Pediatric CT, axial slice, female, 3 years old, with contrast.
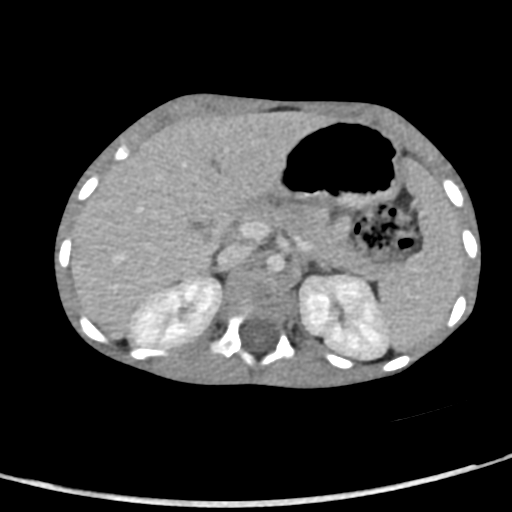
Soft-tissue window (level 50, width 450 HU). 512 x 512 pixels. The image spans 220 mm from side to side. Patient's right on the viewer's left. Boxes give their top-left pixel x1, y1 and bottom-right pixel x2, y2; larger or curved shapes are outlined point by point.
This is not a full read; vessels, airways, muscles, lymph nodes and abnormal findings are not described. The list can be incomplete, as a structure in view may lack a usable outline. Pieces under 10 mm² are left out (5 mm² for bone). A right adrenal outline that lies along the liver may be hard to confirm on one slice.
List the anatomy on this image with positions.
| Organ or tissue | Where |
|---|---|
| Spinal canal | outline [253, 319, 266, 320, 274, 327, 276, 332, 276, 340, 271, 346, 262, 349, 257, 349, 248, 346, 242, 341, 240, 336, 240, 330, 245, 323] |
| Liver | outline [276, 112, 305, 112, 335, 119, 315, 125, 289, 144, 275, 178, 265, 191, 241, 207, 225, 209, 208, 220, 189, 221, 192, 229, 207, 243, 211, 255, 207, 273, 187, 277, 147, 293, 131, 309, 121, 337, 111, 337, 99, 328, 87, 316, 78, 299, 72, 245, 78, 220, 105, 177, 150, 137, 178, 122] |
| Spleen | outline [404, 156, 414, 159, 427, 170, 449, 200, 459, 225, 463, 267, 458, 292, 441, 326, 417, 345, 399, 351, 392, 346, 378, 297, 378, 284, 386, 273, 405, 262, 423, 245, 416, 206, 402, 174] |
| Stomach | outline [333, 121, 362, 122, 381, 130, 395, 141, 400, 181, 392, 197, 354, 209, 324, 198, 288, 197, 279, 191, 279, 169, 288, 148, 309, 130] |
| Pancreas | outline [258, 201, 274, 205, 296, 203, 323, 207, 328, 212, 333, 240, 340, 247, 367, 263, 400, 263, 379, 277, 371, 279, 352, 271, 333, 267, 318, 257, 310, 241, 297, 233, 288, 231, 277, 221, 244, 219, 243, 210] |
| Duodenum | x1=209 y1=210 x2=236 y2=253 |
| Small intestine | outline [343, 215, 348, 215, 351, 218, 349, 234, 354, 244, 354, 248, 352, 250, 343, 247, 334, 238, 332, 224, 336, 218] |
| Large intestine | outline [382, 203, 395, 204, 410, 214, 415, 226, 417, 245, 410, 253, 401, 258, 370, 262, 363, 259, 358, 252, 353, 227, 364, 210] |
| Right kidney | outline [197, 277, 215, 279, 222, 292, 215, 315, 198, 336, 183, 345, 163, 349, 138, 346, 129, 341, 126, 333, 128, 319, 145, 297] |
| Left kidney | outline [336, 274, 357, 276, 370, 287, 389, 333, 387, 349, 381, 356, 362, 360, 340, 355, 329, 349, 321, 337, 305, 328, 299, 305, 302, 283, 309, 276] |
| Skeleton | x1=59 y1=239 x2=71 y2=266; x1=78 y1=177 x2=97 y2=199; x1=80 y1=317 x2=105 y2=341; x1=115 y1=146 x2=127 y2=159; x1=131 y1=347 x2=165 y2=359; outline [234, 317, 242, 318, 238, 325, 240, 348, 238, 351, 234, 352, 229, 356, 226, 356, 220, 352, 214, 351, 212, 346, 223, 337, 228, 329, 230, 320]; x1=262 y1=335 x2=293 y2=364; x1=327 y1=354 x2=351 y2=368; x1=383 y1=356 x2=409 y2=370; x1=443 y1=180 x2=462 y2=206; x1=448 y1=296 x2=465 y2=326; x1=462 y1=230 x2=476 y2=257 |
| Outer skin contour | outline [198, 93, 368, 103, 395, 112, 417, 128, 459, 175, 477, 221, 479, 281, 473, 306, 460, 326, 434, 349, 397, 373, 324, 388, 184, 383, 116, 361, 88, 344, 65, 313, 55, 277, 55, 241, 68, 199, 94, 159, 131, 124, 172, 99] |